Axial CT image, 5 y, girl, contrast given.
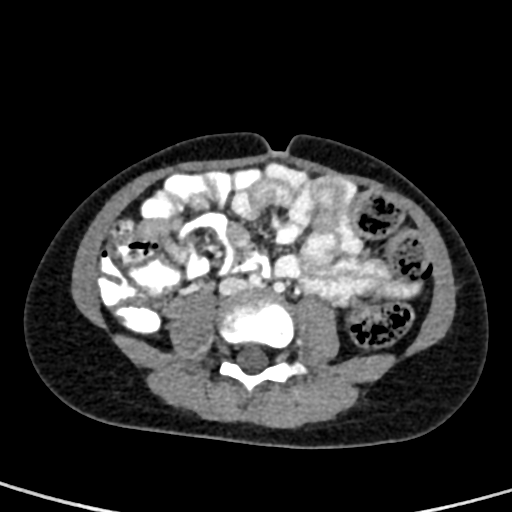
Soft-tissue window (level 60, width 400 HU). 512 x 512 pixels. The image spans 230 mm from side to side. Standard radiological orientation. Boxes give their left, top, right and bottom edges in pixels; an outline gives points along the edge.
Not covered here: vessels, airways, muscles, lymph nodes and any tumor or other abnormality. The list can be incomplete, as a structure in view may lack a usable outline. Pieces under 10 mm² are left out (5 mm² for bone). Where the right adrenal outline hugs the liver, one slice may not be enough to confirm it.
Outlined structures:
[{"structure": "small bowel", "location": ["outline (273, 163) (291, 166) (312, 179) (330, 175) (353, 183) (356, 192) (348, 217) (352, 229) (368, 252) (385, 262) (393, 280) (403, 284) (422, 284) (421, 293) (411, 299) (382, 299) (377, 302) (351, 294) (346, 307) (338, 308) (303, 292) (291, 280) (270, 280) (246, 271) (227, 276) (213, 275) (171, 295) (155, 298) (130, 275) (129, 268) (155, 258) (164, 249) (163, 241) (141, 223) (140, 205) (169, 176) (260, 169)"], "area": "area 52.1 cm²"},
{"structure": "large bowel", "location": ["outline (120, 218) (140, 224) (163, 245) (156, 255) (125, 269) (128, 276) (157, 306) (161, 327) (152, 333) (139, 334) (123, 327) (110, 313) (100, 294) (97, 279) (100, 250) (112, 225)", "outline (352, 297) (359, 298) (370, 304) (394, 301) (410, 304) (414, 310) (413, 322) (404, 335) (392, 346) (377, 350) (364, 349) (351, 340) (344, 324)", "outline (362, 190) (387, 196) (406, 211) (407, 216) (403, 225) (416, 228) (427, 244) (433, 264) (430, 277) (420, 282) (404, 282) (396, 279) (390, 271) (385, 254) (387, 238) (366, 238) (354, 228) (351, 220) (352, 209)"], "area": "area 24.4 cm²"},
{"structure": "bone", "location": ["outline (224, 362) (235, 364) (246, 375) (249, 376) (260, 374) (267, 368) (281, 363) (284, 363) (289, 366) (300, 364) (304, 368) (304, 371) (293, 373) (283, 381) (265, 379) (249, 389) (238, 379) (220, 372) (220, 368)", "left=222, top=304, right=293, bottom=347"]},
{"structure": "body surface (skin)", "location": ["outline (226, 132) (254, 134) (273, 144) (283, 144) (301, 136) (318, 136) (355, 147) (406, 177) (454, 226) (471, 255) (483, 287) (488, 322) (487, 352) (472, 391) (437, 427) (412, 439) (361, 447) (298, 449) (250, 445) (104, 423) (68, 406) (41, 379) (26, 346) (24, 307) (38, 264) (60, 227) (92, 192) (125, 168) (178, 142)"]}]